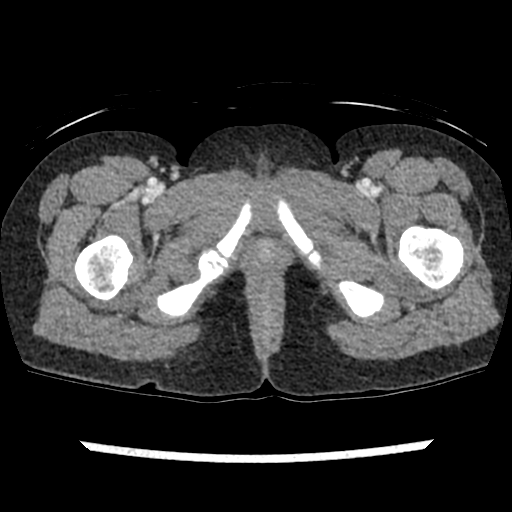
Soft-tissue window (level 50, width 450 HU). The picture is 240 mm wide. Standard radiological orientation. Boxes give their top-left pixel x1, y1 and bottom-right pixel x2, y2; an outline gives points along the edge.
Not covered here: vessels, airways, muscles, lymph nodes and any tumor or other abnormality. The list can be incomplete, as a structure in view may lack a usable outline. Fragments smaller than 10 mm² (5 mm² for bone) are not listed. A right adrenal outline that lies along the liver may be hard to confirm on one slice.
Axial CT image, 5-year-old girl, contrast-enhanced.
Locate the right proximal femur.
Outline [111, 235, 123, 240, 133, 261, 127, 270, 127, 279, 122, 287, 111, 298, 103, 300, 91, 295, 80, 284, 75, 274, 75, 264, 80, 253, 88, 245].
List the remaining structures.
Left proximal femur: outline [415, 225, 447, 232, 456, 237, 461, 244, 463, 264, 460, 272, 449, 283, 437, 290, 419, 279, 398, 256, 400, 235, 408, 227]
Other bones: outline [245, 205, 249, 207, 250, 218, 233, 251, 227, 258, 227, 264, 224, 269, 202, 288, 183, 314, 170, 315, 161, 310, 158, 306, 158, 298, 199, 278, 198, 262, 200, 257, 204, 253, 216, 248, 218, 243, 231, 229]; outline [281, 202, 284, 202, 287, 205, 294, 219, 310, 240, 312, 249, 319, 256, 318, 263, 313, 263, 308, 255, 296, 245, 288, 234, 278, 214, 278, 206]; x1=339 y1=282 x2=383 y2=316
Outer skin contour: outline [395, 122, 437, 128, 470, 146, 494, 172, 510, 210, 510, 301, 493, 348, 485, 363, 475, 372, 445, 383, 403, 392, 298, 396, 264, 388, 235, 395, 202, 397, 155, 389, 121, 391, 57, 379, 37, 372, 22, 356, 1, 302, 1, 216, 32, 170, 58, 145, 89, 132, 129, 130, 155, 135, 186, 151, 214, 132, 237, 125, 288, 124, 332, 140, 363, 126]